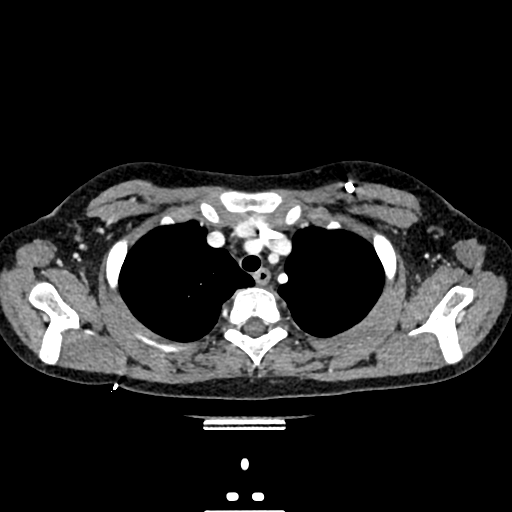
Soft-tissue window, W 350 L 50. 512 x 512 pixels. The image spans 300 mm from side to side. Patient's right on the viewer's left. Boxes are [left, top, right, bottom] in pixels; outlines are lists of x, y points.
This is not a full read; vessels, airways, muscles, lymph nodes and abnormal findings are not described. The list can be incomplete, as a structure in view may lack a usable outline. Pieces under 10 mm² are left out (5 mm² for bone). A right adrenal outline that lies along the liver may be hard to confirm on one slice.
Axial CT, girl aged 10, contrast given.
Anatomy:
Right lung at outline 191,220 205,229 206,243 212,248 226,250 253,279 253,284 239,287 222,303 217,321 207,333 192,341 176,341 151,330 132,313 122,297 118,280 126,256 143,236 159,226; 36.3 cm². Spinal canal: outline 254,317 261,319 265,323 266,327 264,332 257,336 252,336 245,332 243,329 243,325 249,319. The esophagus is at [253, 268, 270, 285]. Left lung: outline 305,228 343,230 358,236 373,249 383,269 381,290 369,310 346,329 323,337 305,331 295,321 288,303 279,293 279,288 289,279 285,266 294,247 294,236; 29.0 cm². The bones are at outline 41,283 52,285 61,299 78,316 78,327 66,328 60,332 60,349 54,363 44,361 39,354 43,336 50,324 50,317 43,310 36,307 29,299 33,288; outline 118,242 125,242 126,253 120,266 116,283 112,286 108,281 106,264 110,251; [159, 346, 175, 351]; [162, 217, 172, 222]; [201, 203, 217, 221]; outline 227,192 236,192 247,195 274,193 281,198 281,201 270,212 258,212 253,209 247,209 241,212 230,211 221,199 222,194; outline 276,327 285,330 287,334 285,337 276,342 264,353 260,358 258,364 255,364 246,352 239,346 235,345 226,339 224,336 224,334 229,329 235,329 242,335 246,335 251,338 258,338 260,336 267,334 270,330; outline 252,288 265,290 273,296 275,307 279,313 279,318 276,321 266,322 259,316 253,314 239,324 233,323 230,320 230,313 234,307 234,302 237,294 241,291; [286, 206, 299, 223]; [328, 222, 338, 227]; outline 377,235 382,236 387,240 395,255 395,271 390,278 387,275 384,266 374,247 374,238; outline 456,286 470,288 473,295 471,301 464,306 455,317 454,323 462,356 451,363 445,359 438,338 433,332 424,331 412,335 410,332 422,326 444,296. Skin surface at outline 342,160 376,162 410,174 466,216 510,243 510,325 491,350 470,369 436,383 399,389 263,401 191,399 139,393 123,389 117,383 113,386 110,383 90,385 53,377 25,363 1,341 1,236 47,214 101,172 130,162 161,162 233,175 280,175.